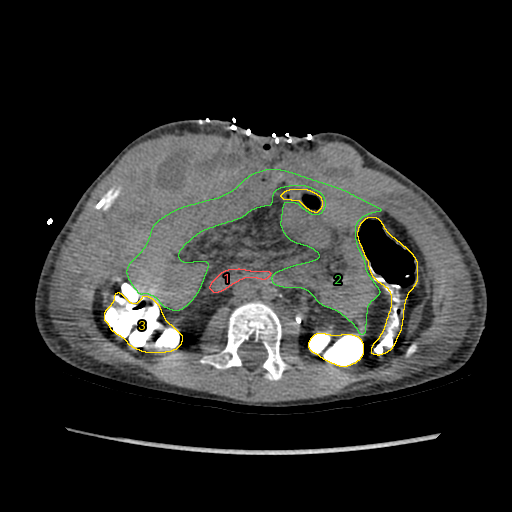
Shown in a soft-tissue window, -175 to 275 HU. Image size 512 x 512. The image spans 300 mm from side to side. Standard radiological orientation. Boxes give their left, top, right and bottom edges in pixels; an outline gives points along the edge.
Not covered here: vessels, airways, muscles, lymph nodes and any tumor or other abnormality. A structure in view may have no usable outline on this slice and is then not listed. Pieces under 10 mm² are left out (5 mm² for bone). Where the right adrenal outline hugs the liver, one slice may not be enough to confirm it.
Axial CT, 8-year-old female.
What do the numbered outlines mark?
1: duodenum
2: small intestine
3: large intestine
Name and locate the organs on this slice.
- Large intestine: outline (117, 292) (132, 303) (136, 303) (142, 296) (152, 298) (159, 305) (165, 319) (182, 335) (181, 344) (176, 349) (165, 352) (145, 352) (129, 345) (122, 337) (112, 331) (104, 320) (104, 312); outline (289, 189) (307, 189) (316, 193) (321, 197) (322, 200) (321, 208) (317, 212) (314, 212) (306, 208) (298, 200) (283, 199) (280, 195) (284, 191); left=308, top=333, right=363, bottom=366; outline (367, 217) (378, 218) (386, 230) (405, 246) (417, 261) (417, 281) (405, 300) (401, 330) (392, 348) (379, 355) (371, 353) (371, 347) (384, 328) (391, 306) (391, 295) (388, 289) (372, 276) (358, 240) (358, 227)
- Liver: outline (144, 224) (147, 225) (148, 229) (143, 245) (129, 259) (117, 275) (113, 277) (111, 273) (111, 265) (114, 258) (130, 237)
- Small intestine: outline (265, 169) (285, 170) (340, 188) (381, 209) (363, 216) (355, 226) (355, 238) (365, 268) (380, 291) (367, 307) (363, 334) (339, 312) (319, 303) (307, 290) (272, 282) (275, 272) (319, 256) (312, 248) (290, 240) (280, 225) (284, 202) (298, 203) (312, 214) (318, 214) (324, 208) (323, 196) (304, 185) (277, 189) (270, 205) (257, 207) (240, 218) (205, 229) (183, 246) (178, 254) (182, 261) (206, 261) (208, 267) (198, 292) (182, 309) (169, 309) (152, 295) (138, 293) (128, 279) (126, 270) (129, 263) (145, 246) (153, 225) (159, 219) (183, 206) (217, 198) (234, 189) (249, 175)
- Duodenum: outline (238, 268) (251, 271) (269, 271) (271, 273) (265, 279) (256, 277) (245, 277) (218, 292) (213, 292) (209, 288) (211, 282) (221, 272) (228, 269)
- Spinal canal: left=239, top=342, right=267, bottom=367
- Skeleton: outline (247, 304) (266, 306) (279, 321) (281, 335) (278, 352) (285, 365) (277, 379) (269, 378) (269, 372) (264, 367) (264, 363) (268, 358) (268, 350) (264, 342) (252, 336) (244, 339) (237, 347) (236, 353) (241, 362) (240, 365) (220, 369) (203, 361) (206, 357) (221, 355) (224, 352) (228, 344) (230, 318) (238, 308)
- Outer skin contour: outline (180, 120) (231, 122) (259, 138) (302, 138) (325, 132) (340, 134) (416, 184) (457, 227) (481, 271) (487, 311) (481, 335) (469, 358) (450, 375) (402, 391) (324, 405) (270, 409) (191, 399) (126, 385) (81, 371) (55, 355) (36, 323) (34, 302) (44, 262) (58, 233) (90, 185) (131, 142) (159, 126)